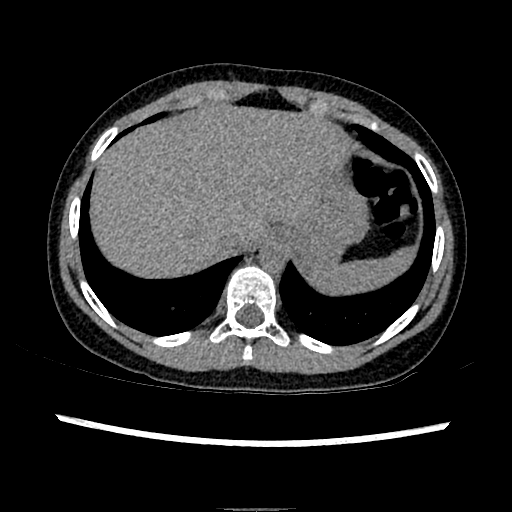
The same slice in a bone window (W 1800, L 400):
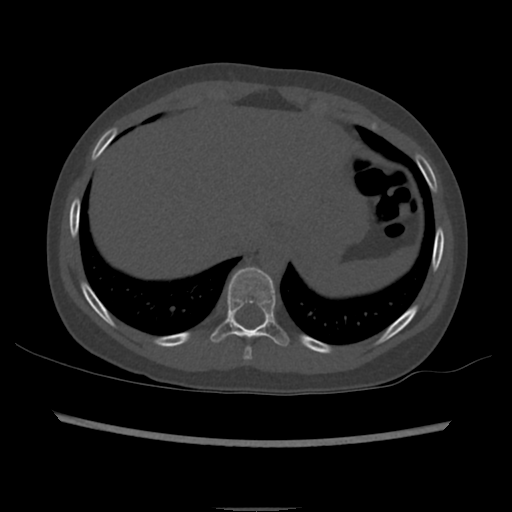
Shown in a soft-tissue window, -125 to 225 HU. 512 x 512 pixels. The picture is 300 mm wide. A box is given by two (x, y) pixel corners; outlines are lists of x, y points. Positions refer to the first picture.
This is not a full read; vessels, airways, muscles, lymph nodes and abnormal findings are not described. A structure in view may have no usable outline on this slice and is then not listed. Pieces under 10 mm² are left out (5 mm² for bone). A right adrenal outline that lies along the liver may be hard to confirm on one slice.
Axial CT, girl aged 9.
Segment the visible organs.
[{"structure": "right lung", "location": ["outline (86, 191) (89, 194) (87, 217) (93, 243) (101, 257) (124, 274) (140, 280) (175, 280) (198, 274) (225, 260) (239, 258) (227, 274) (219, 298) (208, 315) (184, 331) (153, 335) (121, 321) (108, 310) (90, 286) (82, 264) (80, 207)"]},
{"structure": "liver", "location": ["outline (216, 106) (311, 116) (330, 126) (343, 138) (349, 155) (338, 167) (328, 162) (320, 163) (317, 192) (307, 211) (298, 219) (273, 223) (258, 241) (234, 248) (207, 265) (180, 275) (145, 277) (116, 266) (101, 251) (91, 224) (92, 188) (101, 160) (117, 142) (142, 127) (191, 110)"]},
{"structure": "spinal canal", "location": ["(238, 305)-(262, 326)"]},
{"structure": "stomach", "location": ["outline (322, 164) (331, 166) (347, 180) (364, 204) (368, 215) (365, 234) (347, 244) (338, 261) (329, 266) (309, 263) (289, 239) (274, 231) (275, 226) (301, 220) (311, 209) (320, 188)"]},
{"structure": "left lung", "location": ["outline (358, 127) (382, 137) (415, 163) (431, 195) (435, 234) (427, 274) (411, 304) (370, 337) (335, 345) (305, 333) (288, 314) (280, 294) (280, 281) (286, 267) (290, 264) (307, 287) (324, 298) (362, 296) (389, 286) (408, 272) (418, 257) (424, 237) (424, 205) (412, 172) (405, 165) (371, 149) (362, 140)"]},
{"structure": "spleen", "location": ["outline (409, 245) (413, 247) (413, 254) (407, 267) (393, 279) (365, 291) (346, 294) (328, 293) (316, 287) (308, 277) (310, 268) (329, 268) (343, 262) (382, 258)"]},
{"structure": "large intestine", "location": ["outline (355, 156) (367, 158) (387, 170) (399, 168) (407, 175) (419, 207) (417, 212) (406, 220) (407, 228) (401, 237) (389, 239) (384, 235) (376, 224) (367, 200) (355, 188) (351, 177) (351, 162)"]},
{"structure": "bones", "location": ["(69, 198)-(79, 237)", "outline (82, 282) (87, 284) (105, 308) (114, 326) (104, 320) (89, 304) (82, 291)", "outline (112, 128) (116, 128) (115, 135) (104, 150) (95, 159) (92, 159) (92, 151) (97, 142) (108, 130)", "(154, 332)-(189, 347)", "outline (247, 267) (257, 268) (270, 277) (275, 296) (273, 318) (288, 338) (286, 345) (280, 345) (267, 336) (249, 338) (229, 334) (219, 341) (215, 342) (210, 339) (213, 332) (227, 317) (228, 286) (233, 275) (238, 270) with a hole (246, 305) (258, 305) (264, 312) (264, 321) (253, 329) (245, 328) (234, 319) (235, 312)", "(244, 346)-(251, 359)", "outline (302, 335) (308, 336) (329, 346) (331, 350) (328, 353) (321, 353) (310, 349) (301, 342) (300, 337)", "outline (413, 306) (417, 306) (417, 309) (410, 321) (391, 337) (384, 341) (376, 343) (386, 330)", "outline (417, 154) (422, 156) (427, 161) (434, 173) (437, 185) (435, 191) (433, 191) (430, 187) (416, 161) (415, 157)", "(432, 227)-(444, 270)"]},
{"structure": "skin surface", "location": ["outline (214, 63) (320, 72) (369, 88) (389, 98) (412, 116) (443, 155) (459, 189) (465, 215) (465, 272) (455, 309) (444, 332) (429, 354) (407, 373) (374, 387) (334, 393) (273, 395) (203, 391) (155, 381) (122, 369) (85, 348) (64, 324) (50, 286) (46, 241) (52, 197) (68, 156) (87, 129) (130, 90) (174, 70)"]}]